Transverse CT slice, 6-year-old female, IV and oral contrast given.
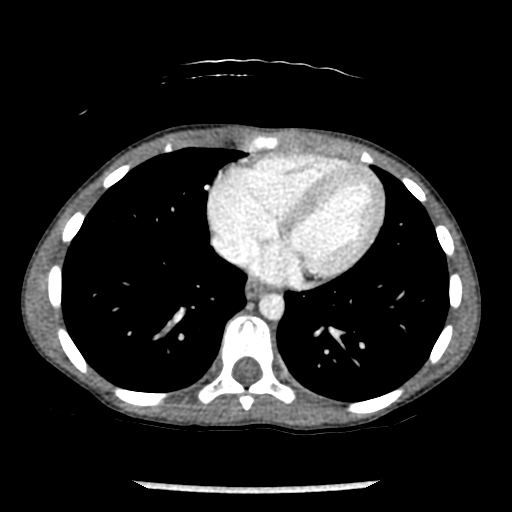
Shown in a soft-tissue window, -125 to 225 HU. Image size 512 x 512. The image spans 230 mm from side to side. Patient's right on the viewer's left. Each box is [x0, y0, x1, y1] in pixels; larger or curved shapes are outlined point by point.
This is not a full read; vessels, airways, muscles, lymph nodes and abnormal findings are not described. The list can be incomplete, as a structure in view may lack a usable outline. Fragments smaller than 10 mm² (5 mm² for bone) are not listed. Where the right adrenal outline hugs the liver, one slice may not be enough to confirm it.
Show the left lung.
Outline 378,169 405,187 422,206 433,227 445,257 447,310 429,354 414,373 380,395 354,401 337,399 307,387 293,375 278,347 278,326 286,312 286,293 297,292 304,298 306,292 335,280 353,268 376,241 386,217 386,189 376,172 with a hole 402,289 406,294 391,310 387,305 with a hole 320,325 333,325 348,332 342,338 350,353 362,364 362,378 326,332 318,338 311,336 311,332.
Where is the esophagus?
At [246, 275, 275, 299].
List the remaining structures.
Right lung: outline 186,148 234,150 241,154 219,167 201,188 205,193 208,243 222,260 245,275 245,302 226,319 215,356 194,381 168,391 129,389 114,383 94,368 74,342 62,306 62,272 72,241 99,200 141,164 with a hole 191,303 196,308 188,311 165,340 148,340 180,305
Heart: outline 267,153 339,159 368,170 381,184 383,223 379,231 352,264 313,286 281,286 220,255 212,245 208,194 214,180 233,164
Spinal canal: [233, 357, 260, 384]
Skeleton: [48, 267, 61, 304]; [59, 331, 85, 371]; [63, 213, 83, 240]; [104, 166, 127, 186]; [117, 390, 162, 405]; outline 241,316 256,317 267,327 272,353 270,367 275,379 292,391 294,397 291,401 287,403 271,393 250,391 250,387 263,377 259,362 250,355 238,358 231,369 230,374 241,385 242,391 220,393 207,402 200,399 200,392 220,375 224,367 222,350 225,335 230,323; [240, 396, 253, 409]; [255, 138, 276, 147]; outline 394,391 399,392 398,396 385,407 375,411 358,413 353,411 351,408 359,402 377,398; [362, 153, 371, 161]; [404, 179, 424, 200]; [431, 326, 451, 361]; [436, 226, 453, 253]; [449, 275, 461, 306]
Outer skin contour: outline 201,123 342,132 384,148 417,171 441,198 457,223 479,283 479,327 469,353 458,368 422,395 377,419 338,431 300,434 261,428 214,430 151,424 110,408 50,364 32,344 21,312 24,275 45,230 74,192 122,150 156,132